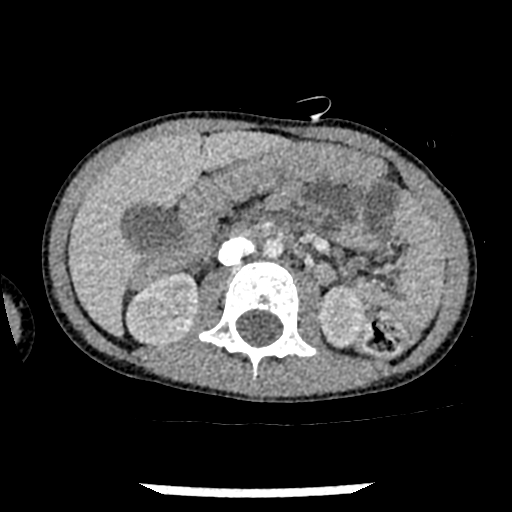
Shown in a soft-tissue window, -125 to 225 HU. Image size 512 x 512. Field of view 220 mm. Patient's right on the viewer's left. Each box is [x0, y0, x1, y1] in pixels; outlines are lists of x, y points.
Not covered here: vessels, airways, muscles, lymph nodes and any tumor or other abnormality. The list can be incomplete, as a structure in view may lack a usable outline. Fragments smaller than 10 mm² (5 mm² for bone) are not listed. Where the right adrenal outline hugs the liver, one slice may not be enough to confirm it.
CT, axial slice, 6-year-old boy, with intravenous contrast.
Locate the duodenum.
Outline 238,223 248,224 267,229 281,227 295,239 299,246 299,251 297,253 294,251 288,242 286,235 283,232 274,233 259,241 255,241 245,235 231,235 229,233 231,227.
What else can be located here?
- Liver: outline 225,131 262,132 290,143 202,170 172,204 135,199 119,210 115,219 117,237 136,260 121,294 122,334 119,336 108,331 85,308 70,272 71,231 84,198 114,163 140,144 185,133 203,137
- Gallbladder: outline 134,201 161,204 183,216 190,228 189,245 179,254 168,258 147,258 132,252 119,235 117,220 122,209
- Large intestine: outline 302,142 357,150 383,160 389,170 365,187 297,175 282,177 270,188 257,191 224,211 210,248 195,268 171,271 138,290 126,289 126,282 137,261 175,258 190,247 192,226 179,204 200,180 244,158; outline 382,313 403,318 419,326 422,330 421,336 410,347 388,359 371,357 354,347 365,320 370,316
- Right kidney: outline 178,273 190,276 196,286 197,311 189,329 179,339 166,343 146,343 136,339 126,325 129,303 145,287
- Small intestine: outline 291,177 341,183 359,191 382,178 389,178 409,192 429,214 439,232 445,269 439,303 425,326 369,305 352,288 357,280 364,279 384,292 395,289 407,247 401,238 389,236 381,249 371,251 342,245 320,234 297,231 271,222 252,222 241,216 244,209 260,203 281,181; [313, 262, 336, 284]
- Left kidney: outline 335,288 346,288 352,291 358,297 363,309 363,320 359,333 354,341 347,346 332,345 322,331 320,319 322,301 325,295
- Bones: outline 257,262 276,264 290,275 297,293 297,333 314,350 312,354 291,353 280,357 267,355 255,365 247,354 230,351 200,337 220,321 230,284 237,272 242,267 with a hole 253,307 273,312 284,327 277,340 260,348 247,344 235,328 237,318
- Skin surface: [1, 290, 33, 339]; outline 191,110 246,112 300,125 319,118 349,120 400,144 440,179 463,211 473,238 477,263 469,314 451,348 426,372 397,387 307,403 260,403 178,389 124,375 87,355 55,320 44,296 42,239 52,203 74,167 95,146 145,120